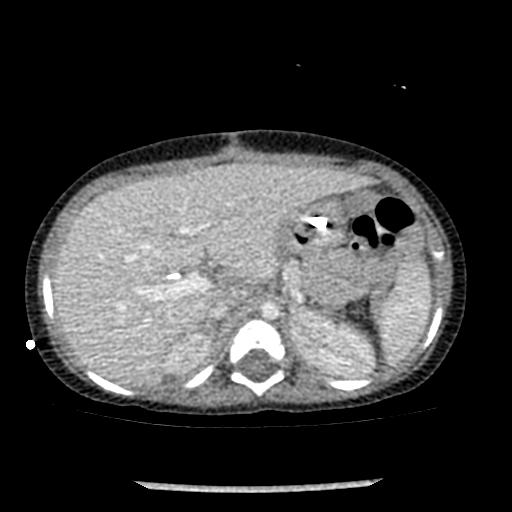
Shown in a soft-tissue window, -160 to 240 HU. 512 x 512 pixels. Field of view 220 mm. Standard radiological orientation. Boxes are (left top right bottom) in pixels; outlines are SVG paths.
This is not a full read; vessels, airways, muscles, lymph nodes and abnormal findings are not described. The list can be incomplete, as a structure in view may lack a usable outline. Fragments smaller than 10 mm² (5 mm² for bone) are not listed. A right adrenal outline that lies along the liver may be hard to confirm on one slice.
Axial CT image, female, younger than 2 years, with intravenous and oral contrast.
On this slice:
- Liver: outline M243 162L339 166L366 172L379 181L321 197L296 209L277 234L273 244L275 263L272 269L263 278L253 281L247 293L236 301L226 305L213 304L193 331L167 347L161 357L163 376L159 384L135 389L114 383L89 369L67 343L53 301L56 261L66 234L77 217L97 196L123 184Z
- Right kidney: outline M201 331L207 333L210 337L211 349L207 358L197 368L188 373L182 375L166 374L162 368V361L164 354L169 347L179 339L189 334Z
- Right adrenal: (197 321 214 342)
- Vertebral canal: outline M255 348L263 349L271 356L275 363L273 373L265 381L260 383H254L247 379L242 373L239 365L243 356L249 350Z
- Stomach: outline M330 197L338 199L345 211L347 237L342 243L316 247L291 255L276 247L280 231L298 209Z
- Left kidney: outline M302 307L315 308L362 331L371 341L375 351V373L365 378H338L308 364L294 346L287 330L288 315Z
- Pancreas: outline M302 258L328 274L343 278L355 288L363 290V296L357 301L348 303L341 309L326 307L314 302L309 297L302 284L300 273V259Z
- Small bowel: outline M388 194L398 195L416 211L425 234L424 250L405 252L395 267L385 269L367 290L302 255L344 244L349 237L350 219L358 214L369 213Z
- Large bowel: outline M359 188H374L382 191L383 195L369 211L356 214H349L344 203V196L348 192Z; outline M391 269L395 271V279L388 291L376 305L372 318L370 315L368 303L370 291L375 283L388 270Z
- Spleen: outline M409 253L422 254L427 260L431 286V312L427 326L416 346L390 367L382 349L376 309L396 282L401 259Z
- Bone: (43 277 53 316); outline M88 372H91L131 393L124 394L106 389L95 382L89 376Z; (186 366 212 387); outline M252 320H261L270 325L278 334L280 340L279 342L283 346L284 351L280 359L272 356L262 347H253L250 348L235 362L231 360L230 349L234 342V338L240 329Z; (231 371 283 395); (330 380 368 390); (424 308 441 346)
- Body surface (skin): outline M260 129L309 132L364 146L403 165L439 199L458 233L466 267L463 316L455 339L439 366L418 386L395 397L351 409L300 414L175 415L109 405L70 389L54 375L34 349L25 306L28 253L49 209L86 171L121 152L187 135Z